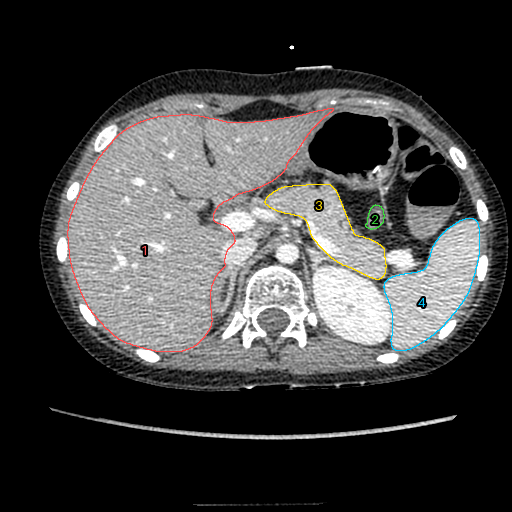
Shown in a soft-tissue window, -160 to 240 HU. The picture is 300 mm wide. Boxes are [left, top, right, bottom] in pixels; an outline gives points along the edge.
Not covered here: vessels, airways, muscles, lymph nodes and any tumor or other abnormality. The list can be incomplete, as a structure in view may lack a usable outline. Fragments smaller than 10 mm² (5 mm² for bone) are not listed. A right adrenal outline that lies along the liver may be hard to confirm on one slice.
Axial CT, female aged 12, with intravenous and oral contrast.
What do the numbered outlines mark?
1: liver
2: small intestine
3: pancreas
4: spleen
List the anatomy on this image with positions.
The spinal canal is at outline 266,310 282,311 287,315 289,323 283,330 278,332 270,332 265,330 261,326 257,318 262,312. Liver: outline 327,108 333,110 310,131 280,175 260,187 237,194 215,210 213,219 227,226 235,241 226,252 225,266 211,286 211,326 196,345 182,351 155,351 126,343 103,326 88,308 74,277 67,230 70,214 88,173 119,133 157,116 191,114 227,122 253,122; 122.6 cm². Spleen at outline 465,218 475,219 479,227 479,255 467,295 445,324 429,338 410,349 393,349 390,341 392,313 384,282 395,275 422,270 438,237; 24.7 cm². The stomach is at outline 341,110 375,112 394,120 394,162 387,178 376,188 353,188 308,168 296,174 288,171 289,163 314,130 328,116; 21.1 cm². Pancreas: outline 306,184 330,184 339,196 353,232 384,248 386,267 381,278 369,277 337,262 312,238 302,217 277,211 264,202 278,188; 17.4 cm². Small intestine: outline 375,204 381,206 383,209 384,217 383,222 378,227 370,229 366,227 365,224 367,222 369,210; 1.2 cm². Large intestine: outline 396,121 414,127 439,150 461,182 461,194 457,204 444,223 427,239 415,238 407,226 408,182 401,170; 16.7 cm². The right adrenal gland is at outline 231,266 236,266 238,269 233,291 224,312 221,316 218,316 214,312 212,303 213,288 219,276; 2.8 cm². The left adrenal gland is at outline 305,244 320,251 329,257 333,262 323,260 314,269 312,269 312,264 307,254; 1.1 cm². The left kidney is at outline 327,265 344,268 377,288 391,316 389,331 380,343 367,345 350,341 326,324 316,304 312,280 314,272; 15.6 cm². Bones: [57, 239, 67, 259]; [67, 183, 78, 198]; [80, 306, 94, 323]; outline 111,126 115,129 115,134 102,149 96,149 95,143 97,137 103,130; [138, 350, 157, 361]; outline 271,266 280,266 299,280 305,306 315,316 314,323 307,320 303,323 305,342 302,345 295,338 284,335 290,322 289,316 284,310 274,307 264,309 258,314 257,323 263,334 255,337 249,345 245,345 241,329 229,336 224,334 234,315 241,311 245,304 246,289 250,279 259,270; [380, 354, 396, 363]; [439, 321, 454, 337]; [450, 148, 465, 167]; [477, 202, 487, 219]; [477, 257, 487, 278]. Skin surface at outline 320,66 366,72 408,88 471,147 489,173 510,220 510,266 497,304 479,334 454,359 430,373 373,385 346,380 330,389 306,389 278,382 233,391 196,391 144,383 111,371 74,338 60,318 40,262 38,239 46,198 72,151 90,127 121,96 162,74 212,68 263,75.